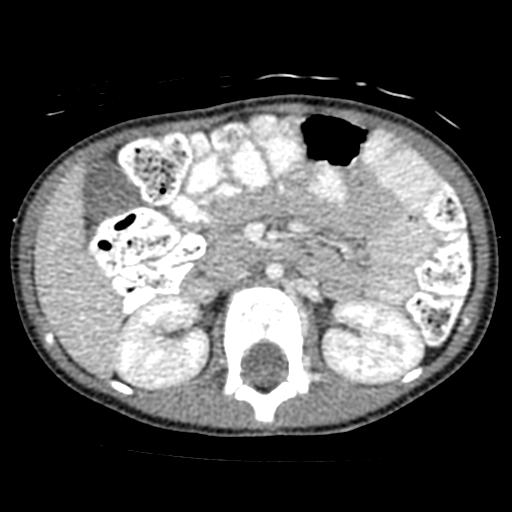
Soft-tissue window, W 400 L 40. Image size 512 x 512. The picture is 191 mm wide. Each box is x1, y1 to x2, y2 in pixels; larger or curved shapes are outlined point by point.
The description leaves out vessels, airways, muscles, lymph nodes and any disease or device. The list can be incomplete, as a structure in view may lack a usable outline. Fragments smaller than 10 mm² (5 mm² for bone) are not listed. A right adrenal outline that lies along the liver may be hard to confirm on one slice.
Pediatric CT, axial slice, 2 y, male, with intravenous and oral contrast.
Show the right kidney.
Outline [170, 295, 188, 298, 198, 305, 199, 315, 193, 325, 208, 337, 208, 357, 201, 371, 189, 381, 164, 388, 142, 389, 126, 382, 116, 372, 114, 355, 118, 339, 132, 314, 146, 304].
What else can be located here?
Spinal canal: outline [262, 339, 272, 340, 278, 343, 284, 349, 287, 356, 288, 367, 284, 377, 271, 385, 258, 385, 248, 381, 242, 375, 240, 367, 241, 358, 245, 349, 253, 342]
Liver: outline [82, 162, 85, 165, 77, 181, 76, 197, 83, 221, 83, 247, 112, 285, 122, 308, 111, 374, 107, 378, 87, 371, 63, 347, 42, 312, 34, 277, 35, 238, 44, 208, 61, 178]
Gallbladder: outline [97, 161, 109, 162, 121, 170, 139, 196, 139, 201, 135, 206, 103, 219, 94, 218, 84, 211, 78, 195, 80, 178, 83, 171, 90, 164]
Duodenum: outline [242, 242, 251, 242, 265, 249, 279, 248, 288, 242, 305, 243, 316, 246, 319, 252, 313, 266, 298, 267, 271, 260, 252, 263, 227, 279, 207, 301, 195, 300, 182, 292, 188, 274, 208, 250]
Small intestine: outline [255, 113, 299, 114, 297, 137, 303, 161, 308, 165, 351, 170, 362, 156, 374, 129, 381, 128, 417, 150, 440, 174, 442, 179, 421, 208, 421, 215, 437, 243, 411, 268, 418, 289, 409, 294, 399, 307, 368, 296, 331, 299, 320, 292, 306, 276, 320, 261, 319, 231, 299, 217, 253, 219, 243, 226, 241, 237, 209, 246, 202, 231, 183, 231, 168, 213, 167, 209, 182, 188, 190, 165, 213, 152, 225, 152, 242, 144, 252, 133, 247, 120]
Large intestine: outline [229, 122, 246, 123, 249, 134, 234, 147, 208, 152, 192, 161, 174, 199, 168, 205, 156, 208, 170, 218, 183, 234, 201, 233, 206, 240, 204, 252, 185, 274, 177, 294, 160, 295, 124, 315, 118, 291, 86, 248, 90, 234, 101, 222, 137, 207, 142, 201, 138, 189, 118, 164, 117, 151, 124, 144, 151, 134, 180, 129, 213, 130]; outline [311, 112, 326, 112, 350, 118, 370, 129, 363, 150, 349, 168, 338, 169, 309, 163, 305, 160, 298, 122]; outline [444, 180, 457, 195, 466, 217, 472, 269, 467, 295, 451, 330, 440, 346, 429, 347, 420, 328, 402, 305, 420, 290, 414, 274, 415, 266, 439, 243, 423, 209]
Left kidney: outline [354, 298, 375, 300, 396, 308, 418, 330, 424, 343, 423, 357, 401, 377, 387, 383, 362, 384, 334, 374, 326, 365, 321, 347, 324, 334, 331, 327, 348, 329, 347, 325, 333, 319, 332, 308, 342, 300]
Skeleton: x1=46 y1=334 x2=51 y2=342; x1=111 y1=382 x2=131 y2=393; outline [254, 287, 277, 289, 291, 298, 301, 321, 301, 360, 310, 364, 307, 390, 282, 401, 275, 408, 271, 421, 258, 420, 248, 401, 237, 399, 234, 392, 225, 392, 229, 368, 224, 332, 229, 306, 235, 293] with a hole [263, 337, 277, 343, 289, 362, 287, 380, 266, 395, 243, 384, 239, 376, 244, 350]; x1=403 y1=369 x2=421 y2=382
Outer skin contour: outline [284, 92, 357, 100, 397, 111, 437, 134, 467, 164, 487, 199, 498, 254, 493, 311, 473, 353, 444, 381, 407, 405, 361, 427, 324, 435, 216, 437, 172, 431, 136, 421, 72, 389, 51, 371, 32, 345, 14, 296, 10, 269, 11, 235, 20, 205, 33, 182, 66, 149, 112, 124, 139, 116]